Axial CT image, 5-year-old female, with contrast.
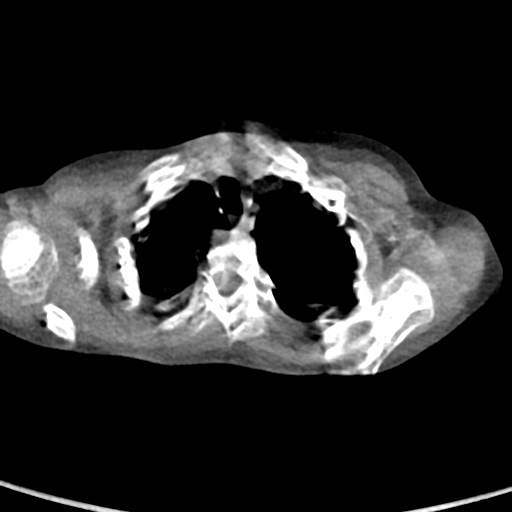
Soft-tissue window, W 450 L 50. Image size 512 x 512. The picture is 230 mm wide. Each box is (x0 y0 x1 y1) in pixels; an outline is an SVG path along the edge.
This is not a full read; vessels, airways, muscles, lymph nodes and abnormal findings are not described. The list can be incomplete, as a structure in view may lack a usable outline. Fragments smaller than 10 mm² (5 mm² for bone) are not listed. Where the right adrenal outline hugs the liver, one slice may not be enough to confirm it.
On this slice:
| Label | Position |
|---|---|
| Right lung | outline M183 192L195 196L208 192L216 201L217 212L226 222L224 225L211 227L205 235L204 246L194 250L195 264L189 280L182 287L174 290L164 286L153 293L147 292L141 284L137 249L149 238L153 219Z |
| Left lung | outline M282 190L306 195L311 206L342 231L353 251L354 265L348 292L333 303L306 302L303 307L309 311V318L295 315L281 305L276 297L278 288L258 253L254 232L260 222L258 217L262 206L257 199Z |
| Esophagus | (238 222 249 234) |
| Bone | (1 222 43 285); (44 304 74 340); (78 233 97 285); outline M120 238H125L130 246L129 255L133 261L132 264L136 271L139 301L136 305L132 307L130 306L131 298L124 288V279L120 271L122 265L119 262V259L121 256L118 251L119 245L116 243Z; outline M167 165H169L170 167L184 165L185 168L179 175L175 177L174 179L177 182L166 191L165 195L167 196L155 202L145 213L136 217V212L144 207L152 196V191L146 188L148 184V174Z; (152 156 177 165); outline M236 229L242 238L254 243L259 272L262 276L267 275L272 285L265 284L255 277L254 283L262 292L268 289L271 291L275 307L269 300H264L259 295L257 305L265 314L262 322L256 321L235 338L229 335L228 331L232 332L246 320V317L241 314L226 328L209 310L204 316L206 308L204 304L173 327L165 328L163 324L184 311L196 295L199 303L208 297L203 290L208 281L203 273L209 275L213 266L208 254L232 240L231 232Z with a hole M227 267L234 269L245 282L231 296L224 298L217 292L212 276L219 271L224 275Z; outline M259 144L263 145L276 155L286 153L287 152L285 149L287 147L303 158L307 165L306 174L312 186L324 199L326 206L319 202L307 190H305L299 181L292 179L289 176L278 175L271 171L266 172L265 169L274 161V159L271 156L267 155L265 153V150Z; outline M349 230L357 233L363 245L366 255L363 275L373 293V304L378 299L380 287L402 269L413 272L427 284L433 304L431 317L429 312L419 309L408 316L393 335V342L411 324L421 323L393 347L375 372L372 371L376 363L374 361L366 368L367 373L358 368L367 355L363 347H348L370 331L372 323L368 320L354 323L347 329L343 354L329 360L324 358L327 349L334 344L324 341V331L335 321L346 320L359 308L358 289L354 284L360 279L358 271L361 262L351 242Z |
| Body surface (skin) | outline M224 118L255 120L308 133L356 132L394 149L435 195L471 213L487 230L502 271L501 284L493 301L441 345L400 367L368 377H304L227 365L172 367L104 359L45 349L1 333V187L35 182L88 154L155 142Z |